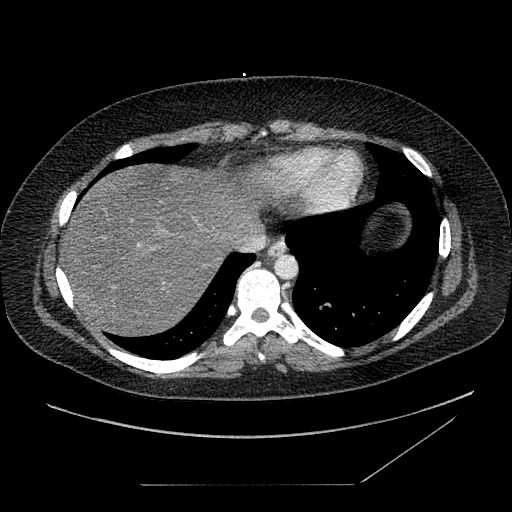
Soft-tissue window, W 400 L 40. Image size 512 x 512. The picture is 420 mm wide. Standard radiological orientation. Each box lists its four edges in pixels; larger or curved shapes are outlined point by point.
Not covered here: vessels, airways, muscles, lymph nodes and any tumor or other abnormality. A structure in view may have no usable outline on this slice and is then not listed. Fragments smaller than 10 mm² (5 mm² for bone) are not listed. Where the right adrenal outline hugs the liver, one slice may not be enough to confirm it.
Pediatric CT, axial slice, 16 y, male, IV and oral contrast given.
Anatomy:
[{"structure": "vertebral canal", "location": ["left=253, top=308, right=267, bottom=321"]},
{"structure": "right lung", "location": ["outline (183, 144) (191, 144) (193, 147) (184, 156) (176, 161) (169, 163) (134, 163) (106, 173) (104, 173) (103, 171) (112, 162) (124, 158) (129, 158) (140, 152) (144, 152) (155, 148) (180, 146)", "outline (233, 253) (252, 254) (255, 258) (236, 279) (233, 296) (218, 326) (199, 345) (173, 359) (156, 359) (134, 353) (112, 340) (112, 336) (122, 338) (153, 336) (177, 325) (195, 306) (224, 261)"]},
{"structure": "left lung", "location": ["outline (369, 143) (403, 155) (427, 180) (439, 217) (437, 255) (421, 298) (393, 328) (361, 345) (336, 345) (314, 332) (294, 307) (292, 292) (300, 265) (288, 246) (288, 234) (290, 227) (299, 220) (313, 216) (333, 218) (376, 198) (380, 170) (367, 147) with a hole (386, 199) (398, 199) (408, 206) (414, 218) (414, 228) (400, 250) (373, 261) (355, 247) (355, 233) (362, 216) with a hole (325, 301) (332, 306) (320, 310) (318, 306)"]},
{"structure": "heart", "location": ["outline (316, 140) (353, 141) (365, 145) (377, 169) (375, 188) (367, 199) (355, 206) (283, 226) (274, 219) (262, 199) (254, 164) (278, 146)"]},
{"structure": "esophagus", "location": ["left=268, top=244, right=280, bottom=256"]},
{"structure": "liver", "location": ["outline (143, 163) (169, 163) (225, 172) (254, 204) (263, 221) (264, 233) (238, 245) (226, 255) (194, 306) (175, 325) (150, 335) (124, 336) (99, 328) (84, 314) (62, 266) (61, 249) (72, 213) (84, 194) (106, 174)"]},
{"structure": "bone", "location": ["outline (58, 269) (61, 270) (65, 275) (71, 290) (71, 305) (69, 305) (66, 302) (58, 285) (56, 278) (56, 271)", "outline (71, 192) (75, 193) (75, 200) (69, 213) (69, 216) (62, 223) (60, 222) (59, 217) (60, 207) (66, 196)", "outline (112, 350) (116, 350) (148, 360) (176, 360) (190, 355) (192, 355) (195, 359) (189, 365) (177, 371) (167, 373) (156, 373) (153, 371) (141, 369) (122, 361) (113, 355) (111, 351)", "left=117, top=145, right=131, bottom=157", "outline (249, 270) (265, 270) (275, 277) (279, 285) (277, 311) (289, 325) (293, 325) (293, 319) (283, 308) (283, 304) (287, 304) (315, 335) (339, 348) (342, 353) (337, 356) (329, 355) (310, 345) (301, 337) (291, 343) (274, 330) (269, 330) (262, 335) (247, 332) (231, 345) (225, 344) (225, 334) (241, 314) (238, 306) (238, 285) with a hole (258, 307) (263, 307) (270, 315) (265, 322) (257, 322) (251, 318) (251, 314)", "left=229, top=307, right=234, bottom=313", "outline (428, 294) (431, 295) (431, 300) (423, 314) (408, 331) (397, 338) (396, 335) (402, 322)", "outline (405, 149) (415, 152) (427, 165) (430, 173) (427, 174) (422, 172) (407, 157) (404, 151)", "left=439, top=220, right=449, bottom=255"]},
{"structure": "body surface (skin)", "location": ["outline (284, 75) (344, 78) (391, 90) (438, 114) (474, 146) (499, 184) (510, 220) (510, 290) (497, 330) (465, 353) (388, 383) (339, 395) (264, 403) (167, 401) (130, 395) (82, 377) (32, 350) (18, 336) (8, 318) (1, 290) (0, 239) (1, 222) (12, 199) (41, 158) (76, 124) (125, 98) (201, 80)"]}]